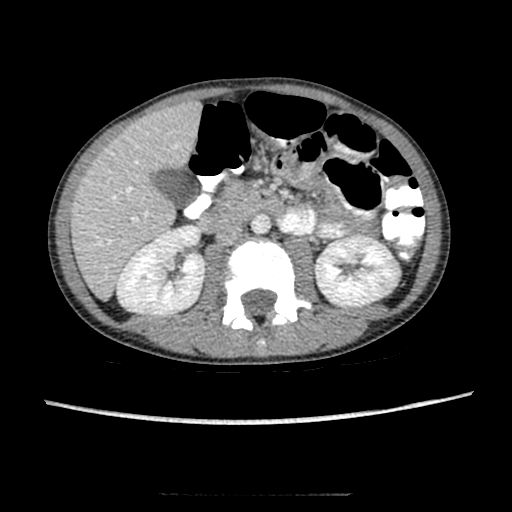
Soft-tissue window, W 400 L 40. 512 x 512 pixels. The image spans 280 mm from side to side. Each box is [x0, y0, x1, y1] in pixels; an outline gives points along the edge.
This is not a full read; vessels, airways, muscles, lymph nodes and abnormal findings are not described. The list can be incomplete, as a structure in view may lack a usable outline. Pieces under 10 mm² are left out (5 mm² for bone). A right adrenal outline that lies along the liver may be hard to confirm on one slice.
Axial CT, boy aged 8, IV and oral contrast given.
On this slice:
- Liver: outline 194,100 200,101 201,111 188,162 183,166 157,169 150,176 154,186 175,210 173,221 168,229 142,243 128,256 111,295 102,301 86,282 72,242 71,216 78,186 101,150 135,122 159,110
- Gallbladder: [152, 169, 197, 206]
- Pancreas: [219, 180, 244, 201]
- Duodenum: outline 249,203 276,204 280,208 280,210 277,213 257,212 210,233 207,233 201,229 200,220 204,214 213,211 227,210
- Small intestine: outline 333,108 358,116 378,132 375,150 365,160 383,183 377,235 355,232 318,240 284,233 276,224 294,192 286,181 271,173 270,161 320,128
- Large intestine: outline 248,90 270,90 312,99 324,103 327,111 319,127 273,152 267,158 265,172 228,178 215,189 206,208 199,215 189,217 184,211 197,199 201,189 189,163 198,142 204,104 215,96; outline 382,135 392,143 410,165 417,178 423,201 424,239 417,249 407,255 391,246 382,234 382,221 388,206 390,187 384,172 373,162
- Right kidney: outline 185,226 195,226 201,233 194,244 181,250 183,258 192,252 203,257 204,277 197,299 183,311 164,315 136,313 123,308 118,301 116,286 134,252 166,232
- Left kidney: outline 352,235 367,236 381,242 399,264 401,274 394,289 381,299 344,308 332,303 322,293 316,281 315,266 326,246
- Skeleton: outline 249,241 276,244 289,258 294,275 294,296 297,300 303,300 310,305 308,308 304,306 296,308 295,321 274,323 277,294 270,289 255,287 239,297 244,315 251,322 251,329 234,329 231,322 223,323 223,309 228,298 226,283 235,275 229,263 230,258 239,246
- Outer skin contour: outline 227,78 290,78 332,88 393,120 422,150 446,200 449,252 435,291 404,324 363,347 328,359 258,366 203,365 165,359 118,343 88,325 70,306 52,270 48,251 48,219 58,183 73,157 104,125 138,104 179,86